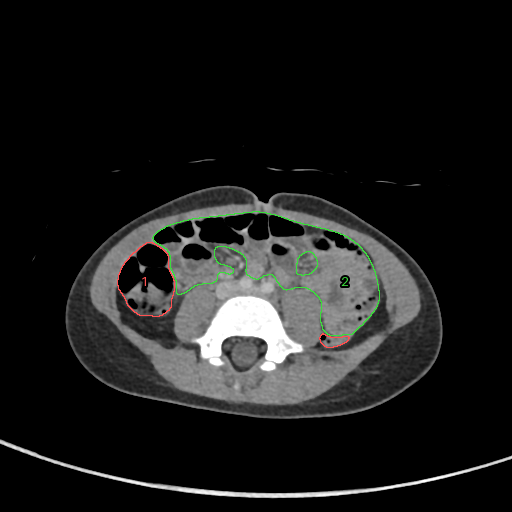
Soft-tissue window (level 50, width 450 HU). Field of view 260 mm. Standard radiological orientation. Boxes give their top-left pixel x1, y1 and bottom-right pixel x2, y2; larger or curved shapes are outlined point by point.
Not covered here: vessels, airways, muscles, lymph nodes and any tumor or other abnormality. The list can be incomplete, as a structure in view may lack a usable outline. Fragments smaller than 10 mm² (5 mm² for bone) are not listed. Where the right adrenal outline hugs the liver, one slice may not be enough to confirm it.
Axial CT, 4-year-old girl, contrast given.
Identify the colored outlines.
1: large intestine
2: small intestine
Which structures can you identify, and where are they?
Small intestine: outline [252, 211, 275, 214, 338, 232, 362, 248, 375, 271, 379, 300, 371, 315, 352, 334, 327, 334, 320, 322, 321, 302, 312, 291, 305, 287, 283, 289, 271, 274, 258, 279, 250, 277, 245, 271, 243, 255, 225, 246, 216, 247, 214, 256, 219, 263, 233, 268, 232, 273, 220, 272, 212, 283, 198, 284, 184, 293, 176, 293, 169, 253, 153, 240, 153, 235, 165, 226, 183, 220] with a hole [307, 251, 314, 255, 317, 265, 308, 274, 298, 274, 297, 259]. Large intestine: outline [146, 242, 156, 244, 167, 253, 168, 267, 174, 280, 171, 307, 159, 316, 139, 315, 134, 312, 127, 305, 117, 285, 118, 274, 124, 262]; x1=319 y1=333 x2=349 y2=347. The bones are at outline [237, 296, 253, 296, 267, 301, 277, 313, 285, 334, 293, 342, 299, 344, 301, 350, 288, 353, 282, 361, 274, 363, 273, 369, 264, 370, 261, 366, 267, 360, 265, 358, 268, 345, 266, 341, 252, 335, 230, 335, 221, 343, 221, 353, 218, 357, 222, 363, 220, 365, 210, 363, 208, 358, 202, 356, 201, 346, 196, 340, 206, 333, 220, 308, 229, 299]. Skin surface: outline [215, 186, 235, 186, 261, 197, 282, 193, 316, 196, 348, 210, 399, 245, 425, 274, 439, 306, 441, 342, 427, 372, 399, 395, 370, 409, 340, 416, 297, 419, 248, 417, 158, 401, 115, 389, 91, 374, 74, 353, 66, 329, 68, 296, 79, 271, 105, 240, 132, 220, 180, 196].